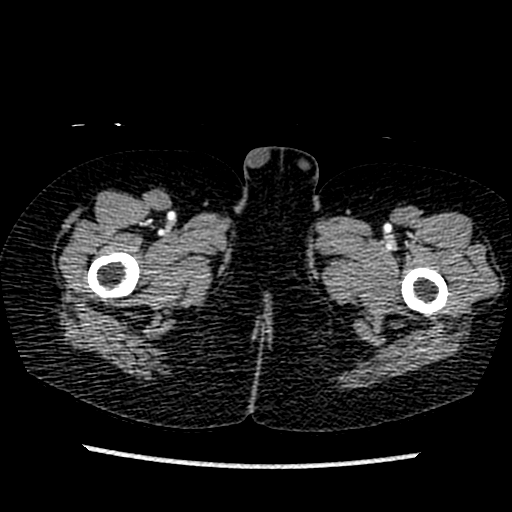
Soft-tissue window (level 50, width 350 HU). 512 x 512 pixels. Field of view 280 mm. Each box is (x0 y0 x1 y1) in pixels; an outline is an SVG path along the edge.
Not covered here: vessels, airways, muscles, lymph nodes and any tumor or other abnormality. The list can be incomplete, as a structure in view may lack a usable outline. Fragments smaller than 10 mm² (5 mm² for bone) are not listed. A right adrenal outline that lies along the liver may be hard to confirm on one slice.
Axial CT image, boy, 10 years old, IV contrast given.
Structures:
- Gonads (testes): outline M260 147H266L269 149L268 160L263 165L256 168H251L247 166L245 160L248 153L251 150Z; (298 159 310 169)
- Bones: outline M113 253H126L130 255L137 262L139 276L134 288L128 294L123 296L102 297L88 286L87 274L96 259Z; outline M420 267L431 269L439 274L446 285L448 293L444 305L428 314L411 308L404 300L401 291V283L406 275L413 269Z
- Skin surface: outline M266 146L301 150L328 176L363 164H413L461 174L485 185L501 198L510 213V299L489 359L471 392L454 405L433 413L351 433L285 434L251 422L215 431L180 432L117 419L36 380L27 369L14 339L1 298L0 271L1 242L31 200L67 170L113 152L193 150L237 165L251 148Z